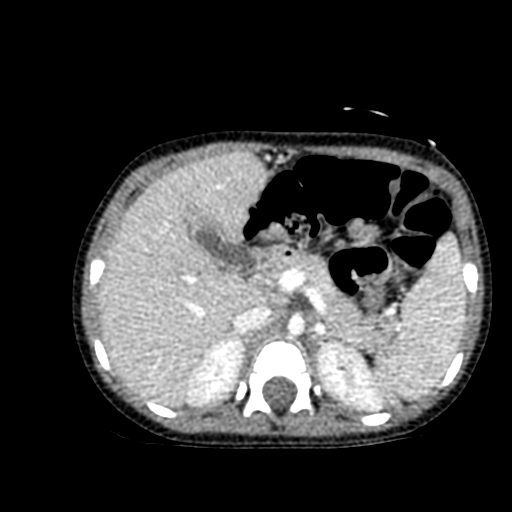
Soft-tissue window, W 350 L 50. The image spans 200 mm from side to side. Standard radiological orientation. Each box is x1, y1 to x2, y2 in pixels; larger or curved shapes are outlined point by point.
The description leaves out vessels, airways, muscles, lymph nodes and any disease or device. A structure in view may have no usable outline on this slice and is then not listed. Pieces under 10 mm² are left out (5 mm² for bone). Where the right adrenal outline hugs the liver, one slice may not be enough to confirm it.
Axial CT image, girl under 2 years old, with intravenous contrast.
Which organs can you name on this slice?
Liver, right kidney, gallbladder, large intestine, duodenum, spinal canal, pancreas, left kidney, small intestine and spleen.
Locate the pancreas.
Outline [305, 255, 316, 258, 323, 265, 335, 293, 343, 301, 351, 304, 359, 311, 361, 324, 364, 328, 391, 334, 391, 338, 384, 348, 378, 351, 363, 349, 344, 340, 331, 329, 326, 321, 328, 303, 324, 295, 314, 285, 304, 269, 295, 267, 292, 264, 297, 258]; 4.1 cm².
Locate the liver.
Outline [231, 152, 254, 155, 266, 172, 265, 181, 249, 209, 239, 237, 205, 217, 195, 219, 186, 234, 208, 261, 247, 282, 256, 292, 257, 302, 241, 310, 198, 356, 185, 380, 182, 403, 179, 406, 157, 403, 129, 388, 115, 372, 106, 353, 98, 311, 106, 263, 126, 214, 148, 187, 181, 166]; 39.5 cm².
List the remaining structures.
- Right kidney: outline [228, 337, 240, 339, 244, 350, 241, 369, 235, 385, 223, 397, 211, 404, 191, 406, 186, 401, 186, 389, 194, 368, 213, 344]; 4.2 cm²
- Gallbladder: outline [200, 220, 214, 223, 234, 239, 252, 249, 258, 258, 257, 267, 248, 274, 235, 273, 225, 269, 205, 256, 190, 239, 190, 229, 192, 225]; 3.3 cm²
- Large intestine: outline [307, 154, 392, 162, 419, 170, 433, 181, 449, 203, 453, 216, 450, 227, 438, 238, 418, 273, 399, 281, 393, 279, 393, 258, 388, 242, 397, 224, 392, 218, 358, 220, 344, 227, 329, 227, 314, 240, 304, 238, 292, 243, 278, 227, 267, 229, 251, 241, 243, 237, 248, 217, 269, 178, 293, 159]; outline [373, 284, 385, 285, 387, 288, 387, 300, 385, 305, 378, 312, 374, 314, 369, 314, 363, 308, 360, 300, 363, 290, 367, 286]; 23.5 cm²
- Duodenum: x1=262 y1=244 x2=296 y2=277
- Spinal canal: outline [278, 378, 290, 381, 295, 390, 295, 395, 291, 405, 282, 410, 275, 409, 270, 406, 264, 397, 265, 385, 269, 381]
- Left kidney: outline [329, 341, 343, 342, 358, 351, 384, 399, 385, 405, 381, 410, 368, 412, 349, 407, 336, 401, 325, 391, 318, 377, 317, 358, 322, 346]; 5.0 cm²
- Small intestine: outline [360, 222, 376, 224, 379, 227, 381, 233, 376, 240, 387, 250, 391, 260, 391, 270, 385, 281, 364, 281, 358, 293, 350, 300, 343, 296, 334, 285, 327, 267, 327, 259, 336, 243, 354, 241, 347, 228]; 5.0 cm²
- Spleen: outline [448, 232, 457, 242, 465, 291, 461, 335, 448, 367, 435, 386, 412, 401, 402, 401, 396, 408, 380, 389, 372, 362, 391, 346, 400, 333, 402, 301, 423, 272, 439, 240]; 13.8 cm²
- Bones: x1=90 y1=260 x2=104 y2=284; x1=95 y1=340 x2=109 y2=369; x1=148 y1=402 x2=175 y2=417; x1=236 y1=384 x2=244 y2=399; outline [276, 341, 289, 343, 299, 350, 310, 381, 307, 394, 310, 409, 302, 408, 296, 412, 291, 411, 290, 408, 296, 399, 298, 391, 297, 386, 292, 380, 283, 375, 274, 375, 264, 382, 261, 390, 263, 399, 269, 407, 269, 412, 255, 409, 246, 416, 244, 415, 244, 410, 251, 394, 249, 379, 254, 371, 256, 358, 264, 346]; x1=362 y1=413 x2=389 y2=425; x1=442 y1=353 x2=462 y2=385; x1=463 y1=263 x2=477 y2=292
- Skin surface: outline [225, 129, 365, 131, 406, 137, 436, 147, 466, 180, 483, 220, 491, 256, 493, 302, 489, 334, 461, 394, 444, 412, 410, 437, 339, 449, 181, 447, 127, 419, 93, 383, 78, 351, 71, 319, 74, 253, 92, 213, 119, 172, 140, 152, 172, 138]